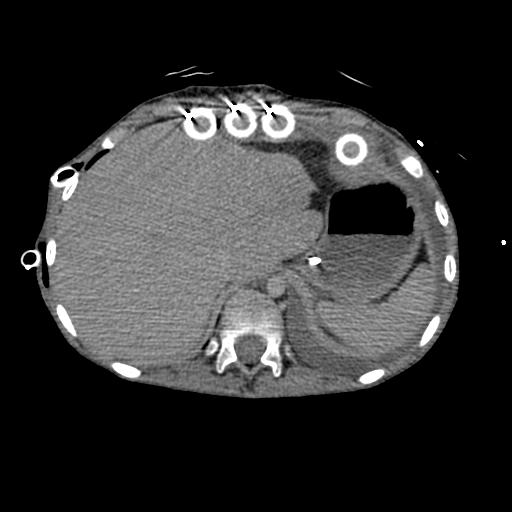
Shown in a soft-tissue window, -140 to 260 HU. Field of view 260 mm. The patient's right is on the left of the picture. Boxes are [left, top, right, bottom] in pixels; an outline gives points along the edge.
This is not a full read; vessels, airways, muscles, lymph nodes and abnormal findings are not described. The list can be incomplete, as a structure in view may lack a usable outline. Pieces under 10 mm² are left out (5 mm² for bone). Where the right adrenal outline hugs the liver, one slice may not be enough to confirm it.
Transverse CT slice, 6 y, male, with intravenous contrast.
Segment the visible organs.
Liver at outline 163,123 177,124 185,136 195,141 225,139 247,150 292,157 315,185 308,203 322,213 323,219 317,238 306,250 257,275 227,279 215,296 201,335 185,356 168,364 145,366 109,357 83,340 56,294 53,270 62,215 84,177 105,156 133,136; area 110.6 cm². Vertebral canal: [234, 336, 264, 361]. Stomach at outline 376,179 394,180 410,194 421,223 419,244 405,273 389,290 365,301 341,300 317,288 292,263 311,250 322,237 330,195 342,186; area 27.9 cm². Spleen: outline 423,262 428,266 433,280 431,310 417,332 397,347 375,354 363,353 338,339 316,317 315,306 320,300 352,305 385,303; area 14.5 cm². Bone at [46, 240, 56, 264]; [56, 305, 75, 335]; [62, 179, 77, 200]; [102, 138, 113, 147]; [112, 362, 139, 377]; [207, 338, 216, 353]; outline 253,324 255,324 256,325 263,325 264,326 267,326 270,328 273,328 275,330 276,330 278,332 279,332 279,333 277,335 279,338 279,339 278,340 278,341 279,342 277,345 278,346 277,347 277,349 278,350 279,353 281,355 281,370 280,371 279,374 278,375 275,375 274,374 274,371 273,370 272,367 270,365 268,365 267,364 264,363 262,361 262,360 261,359 261,357 263,355 263,354 265,352 265,351 267,348 267,344 268,343 268,341 266,339 265,340 264,340 259,335 255,335 254,334 251,334 250,335 249,334 248,335 243,335 241,337 241,339 239,341 236,341 236,338 235,337 233,339 233,349 234,350 234,351 235,352 235,354 236,355 236,361 235,362 235,365 234,365 234,364 232,362 230,362 229,363 226,364 223,367 223,368 220,371 219,371 216,368 216,360 217,359 217,357 218,356 218,355 220,353 220,351 222,348 222,340 224,338 230,338 231,337 236,337 239,334 243,334 245,332 248,331 251,328 251,327; [284, 345, 295, 361]; [360, 369, 383, 383]; [402, 156, 421, 177]; [420, 316, 439, 345]; [435, 202, 447, 225]; [444, 255, 455, 280]. The body surface (skin) is at outline 192,84 261,84 298,96 349,104 397,130 416,149 447,201 455,223 459,255 455,305 437,340 416,363 382,383 356,391 300,397 240,398 180,391 123,379 81,355 65,339 44,301 35,262 50,183 58,172 128,111 150,98.